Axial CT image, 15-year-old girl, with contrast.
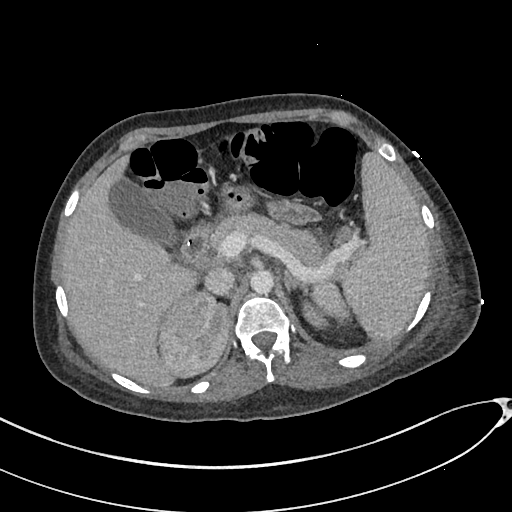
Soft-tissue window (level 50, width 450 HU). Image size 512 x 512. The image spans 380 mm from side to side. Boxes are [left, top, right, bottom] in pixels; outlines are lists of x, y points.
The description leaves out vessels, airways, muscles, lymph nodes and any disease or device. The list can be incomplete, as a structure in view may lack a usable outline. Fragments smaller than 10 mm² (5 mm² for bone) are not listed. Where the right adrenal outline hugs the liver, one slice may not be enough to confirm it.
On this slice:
| Structure | Location |
|---|---|
| Liver | outline 125,154 128,157 123,172 110,179 103,191 103,204 108,216 128,234 160,246 175,262 195,270 200,279 197,287 170,304 158,322 154,336 157,360 162,371 174,380 157,387 108,367 84,346 72,327 68,297 60,280 62,242 80,198 107,168 |
| Gallbladder | outline 121,176 138,184 173,223 175,237 171,243 161,245 135,235 120,226 111,216 106,205 105,193 108,185 115,178 |
| Large bowel | outline 176,136 185,136 194,142 211,179 200,214 186,221 173,217 135,178 128,166 131,151 136,146; outline 283,120 339,124 356,135 359,146 357,181 354,192 343,205 325,208 262,191 244,180 216,151 216,141 225,134 |
| Right kidney | outline 194,291 207,292 217,303 226,305 230,315 230,328 225,348 217,362 206,371 180,378 166,371 158,348 158,335 172,306 180,298 |
| Duodenum | [178, 220, 213, 263] |
| Pancreas | outline 243,213 259,214 276,222 298,226 310,231 320,241 325,253 325,261 318,266 306,266 272,239 264,236 251,236 239,230 229,232 222,238 217,249 212,248 210,238 216,225 228,216; [332, 225, 353, 246] |
| Stomach | [217, 181, 256, 214] |
| Vertebral canal | [253, 331, 275, 350] |
| Small bowel | [265, 199, 321, 225] |
| Left adrenal | outline 285,271 288,272 295,280 306,284 308,286 308,293 304,294 299,287 295,287 292,290 288,290 285,286 284,281 283,273 |
| Left kidney | [302, 301, 328, 328] |
| Spleen | outline 367,151 378,154 406,185 419,210 429,245 428,276 415,311 401,330 382,340 369,337 355,317 341,323 334,322 310,295 316,284 341,284 353,262 370,244 361,187 361,159 |
| Bone | [56, 286, 68, 315]; outline 75,191 78,194 76,206 69,215 66,215 64,212 66,204 71,195; outline 113,374 120,375 132,381 140,387 147,390 147,392 138,392 123,386 114,379 112,375; [192, 381, 208, 393]; outline 255,297 267,298 275,302 287,318 289,324 287,330 289,336 288,361 285,360 285,352 283,350 280,352 272,348 277,337 274,331 263,329 251,337 252,343 259,349 258,355 261,354 267,359 270,354 273,354 270,362 270,369 273,376 271,381 267,379 265,364 257,358 252,358 246,354 236,334 236,325 241,307 248,300; [339, 355, 365, 367]; [379, 144, 395, 160]; outline 428,292 429,302 423,315 412,327 408,329 416,315 420,302; [421, 206, 433, 227] |
| Body surface (skin) | outline 268,94 320,94 350,102 377,119 419,157 451,205 473,255 481,308 472,331 440,361 379,389 307,415 267,421 160,421 122,413 86,399 49,371 40,356 34,335 32,305 38,245 50,207 66,176 96,137 126,118 146,112 195,108 |